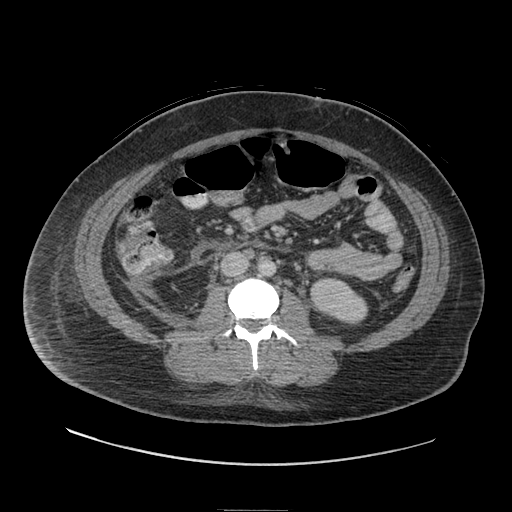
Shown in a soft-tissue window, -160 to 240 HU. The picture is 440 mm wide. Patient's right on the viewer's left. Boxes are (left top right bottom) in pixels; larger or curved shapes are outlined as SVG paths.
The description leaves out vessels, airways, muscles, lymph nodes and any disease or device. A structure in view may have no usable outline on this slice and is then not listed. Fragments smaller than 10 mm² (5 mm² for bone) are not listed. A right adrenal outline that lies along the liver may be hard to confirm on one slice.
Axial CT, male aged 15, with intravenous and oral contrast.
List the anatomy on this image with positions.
Small intestine at (171 172 209 209); outline M350 173L370 174L381 180L383 189L379 197L395 216L403 238L399 252L403 257L402 264L378 278L363 280L313 270L307 264L312 252L337 248L344 240L371 254L385 255L390 250L386 235L366 224L363 213L368 202L358 197H347L310 220L287 210L281 219L253 231H246L228 215L230 210L239 207L248 206L256 211L267 204L336 191Z; about 56.4 cm² on this slice. Large intestine at outline M143 192L153 197L152 221L155 232L158 239L171 252L173 257L165 265L130 275L125 272L120 260L123 220L130 202L136 195Z; outline M253 135L308 140L343 155L350 163L349 170L331 186L296 191L281 184L263 160L243 201L231 207L217 206L212 203L207 189L183 172L184 160Z; outline M405 265L413 266L415 268V272L407 286L399 293H395L392 290L394 281L401 269Z; about 77.2 cm² on this slice. The left kidney is at (311 278 367 322); about 13.2 cm² on this slice. Skeleton: (225 330 231 335); (228 279 278 319); outline M237 324L245 328L250 333H257L263 327L268 324H271L283 330L295 341V343L283 336L278 338L273 330L269 338L261 339L257 344L256 355L258 366L256 369H254L252 363L253 360L251 346L247 340L239 338L236 335L234 328Z. The outer skin contour is at outline M231 90L296 92L355 104L400 129L443 174L471 222L481 255L484 280L481 312L469 340L465 363L447 389L390 413L325 425L264 427L196 423L142 413L92 395L57 377L40 360L24 324V277L36 239L64 191L90 163L143 121L183 102Z.